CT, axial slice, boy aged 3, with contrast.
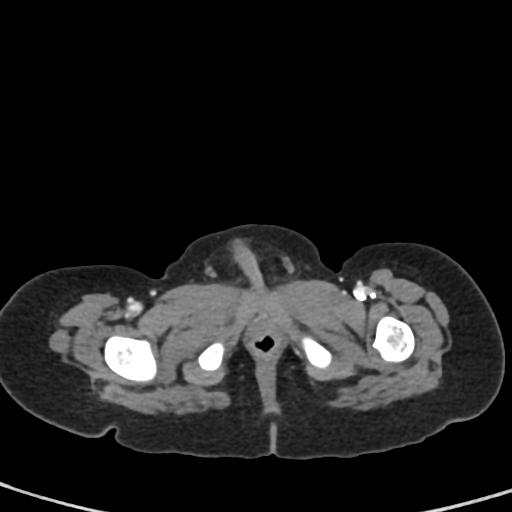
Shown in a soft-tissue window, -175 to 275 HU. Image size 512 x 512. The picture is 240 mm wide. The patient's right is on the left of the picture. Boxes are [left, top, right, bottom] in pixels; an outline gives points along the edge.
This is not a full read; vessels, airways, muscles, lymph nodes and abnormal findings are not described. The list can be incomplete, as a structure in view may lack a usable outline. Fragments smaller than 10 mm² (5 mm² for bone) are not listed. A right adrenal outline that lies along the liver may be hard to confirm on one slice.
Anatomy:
Rectum at [250, 330, 278, 360]; area 1.3 cm². The upper right femur is at [104, 336, 156, 380]; area 4.0 cm². The upper left femur is at [373, 317, 413, 361]; area 3.1 cm². Remaining bones: [199, 343, 223, 370]; [303, 338, 330, 367]. Body surface (skin) at outline 248,224 275,225 292,230 305,237 331,263 341,262 364,247 391,242 429,246 452,258 483,293 501,332 506,368 494,399 476,416 424,441 381,453 307,460 222,459 143,453 111,439 76,435 38,419 1,391 1,302 24,283 50,270 80,265 117,265 148,274 157,273 196,240.